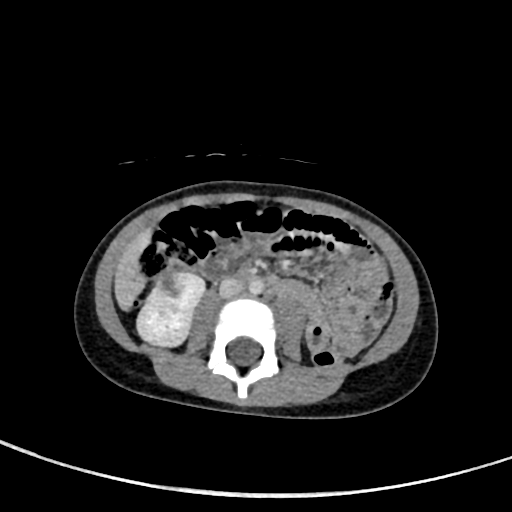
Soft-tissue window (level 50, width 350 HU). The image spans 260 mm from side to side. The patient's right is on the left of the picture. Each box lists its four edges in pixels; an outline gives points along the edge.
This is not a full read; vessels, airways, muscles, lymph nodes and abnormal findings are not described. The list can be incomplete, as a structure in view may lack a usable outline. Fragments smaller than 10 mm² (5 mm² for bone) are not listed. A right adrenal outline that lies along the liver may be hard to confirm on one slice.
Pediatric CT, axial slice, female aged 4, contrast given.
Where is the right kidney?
Outline (178, 272) (192, 273) (201, 277) (204, 280) (205, 289) (193, 310) (191, 326) (185, 339) (174, 347) (151, 345) (138, 333) (137, 315) (158, 278) (164, 274).
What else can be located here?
Liver: outline (146, 228) (151, 229) (150, 239) (140, 251) (137, 259) (137, 272) (143, 280) (143, 286) (134, 297) (129, 309) (123, 310) (118, 303) (115, 291) (116, 270) (120, 258) (128, 243) (138, 233)
Duodenum: left=236, top=267, right=249, bottom=278
Small intestine: outline (207, 206) (220, 207) (236, 223) (249, 219) (262, 207) (280, 206) (332, 214) (351, 224) (382, 255) (393, 284) (391, 312) (375, 339) (350, 358) (328, 349) (312, 351) (306, 343) (308, 313) (303, 303) (289, 294) (266, 294) (264, 276) (273, 274) (305, 284) (321, 297) (324, 286) (333, 275) (330, 252) (325, 247) (316, 246) (316, 254) (312, 256) (261, 255) (250, 266) (238, 266) (229, 277) (216, 281) (208, 281) (188, 271) (216, 250) (214, 238) (200, 227)
Large intestine: outline (190, 205) (199, 205) (204, 210) (198, 226) (202, 232) (212, 238) (215, 246) (213, 251) (193, 267) (160, 274) (143, 303) (132, 309) (134, 300) (145, 285) (145, 280) (138, 269) (139, 259) (152, 239) (154, 227) (162, 217) (176, 208); left=224, top=199, right=255, bottom=221; left=312, top=351, right=341, bottom=366
Bones: outline (246, 299) (263, 304) (271, 313) (272, 329) (275, 333) (273, 345) (277, 371) (270, 376) (249, 383) (246, 388) (246, 396) (242, 398) (238, 395) (237, 382) (222, 374) (214, 373) (208, 364) (214, 349) (215, 331) (220, 323) (220, 315) (224, 307) (231, 302) with a hole (237, 335) (249, 335) (264, 348) (260, 364) (245, 378) (239, 378) (235, 370) (225, 362) (224, 347)
Skin surface: outline (217, 180) (288, 184) (336, 194) (375, 214) (409, 244) (427, 274) (437, 312) (437, 343) (433, 360) (421, 382) (409, 394) (387, 407) (353, 417) (264, 417) (192, 407) (140, 395) (110, 381) (89, 362) (76, 335) (74, 300) (82, 272) (98, 243) (119, 220) (145, 202) (185, 186)